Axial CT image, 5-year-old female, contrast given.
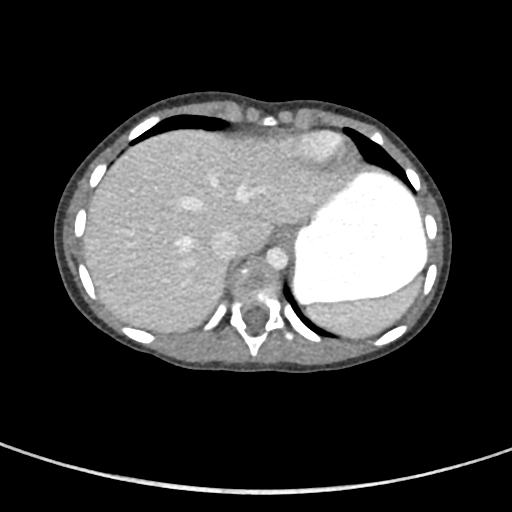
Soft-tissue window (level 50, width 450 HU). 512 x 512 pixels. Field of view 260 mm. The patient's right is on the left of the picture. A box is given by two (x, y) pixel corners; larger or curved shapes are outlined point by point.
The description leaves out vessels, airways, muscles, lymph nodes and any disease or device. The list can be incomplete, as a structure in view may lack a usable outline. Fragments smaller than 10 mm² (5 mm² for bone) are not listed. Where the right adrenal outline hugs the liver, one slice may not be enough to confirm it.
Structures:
| Structure | Location |
|---|---|
| Liver | outline (186, 130) (225, 138) (251, 138) (255, 140) (256, 150) (274, 162) (324, 174) (347, 173) (301, 221) (275, 226) (260, 248) (229, 261) (221, 294) (202, 322) (186, 331) (162, 332) (130, 325) (102, 303) (84, 258) (85, 233) (92, 200) (111, 167) (125, 153) (147, 140); 81.9 cm² |
| Right lung | outline (175, 116) (203, 116) (206, 118) (217, 119) (222, 122) (222, 125) (214, 129) (205, 129) (203, 127) (176, 127) (174, 129) (166, 129) (164, 131) (154, 133) (152, 135) (143, 137) (142, 136) (163, 120); 2.1 cm² |
| Spinal canal | (244, 308)-(267, 330) |
| Heart | outline (316, 130) (337, 132) (348, 138) (357, 149) (356, 162) (350, 168) (339, 172) (318, 171) (275, 160) (262, 153) (257, 146) (257, 141) (267, 135); 8.4 cm² |
| Esophagus | (274, 226)-(297, 242) |
| Left lung | outline (348, 129) (354, 130) (376, 144) (402, 170) (404, 178) (381, 165) (369, 161) (362, 154) (356, 142) (347, 133) (346, 131); 2.2 cm² |
| Stomach | outline (361, 168) (374, 168) (389, 174) (411, 194) (425, 235) (425, 263) (414, 278) (388, 295) (303, 305) (297, 300) (292, 285) (294, 243) (299, 227) (351, 172); 35.9 cm² |
| Spleen | outline (420, 276) (423, 278) (419, 290) (407, 308) (389, 325) (370, 335) (347, 337) (319, 324) (306, 311) (306, 308) (311, 305) (384, 298) (405, 288); 8.1 cm² |
| Bones | (75, 210)-(85, 235); (79, 266)-(94, 297); (90, 165)-(105, 186); (123, 328)-(153, 343); (129, 117)-(158, 139); (206, 305)-(225, 329); outline (236, 303) (240, 304) (239, 310) (241, 318) (245, 324) (244, 331) (250, 337) (253, 338) (258, 337) (264, 333) (266, 335) (264, 340) (259, 345) (257, 352) (254, 355) (251, 353) (249, 346) (237, 328) (231, 323) (232, 307); outline (263, 291) (279, 303) (279, 316) (283, 323) (281, 327) (270, 330) (266, 329) (266, 323) (270, 316) (270, 310) (268, 306) (258, 298) (258, 294); (264, 118)-(275, 125); outline (288, 305) (299, 320) (319, 338) (318, 341) (308, 339) (294, 328) (284, 312) (284, 309); (372, 133)-(382, 143); (376, 326)-(405, 345); (406, 169)-(419, 189); (424, 265)-(436, 293); (425, 216)-(436, 238) |
| Skin surface | outline (195, 92) (229, 92) (276, 102) (329, 102) (377, 120) (404, 143) (436, 185) (445, 204) (451, 231) (451, 256) (443, 293) (431, 317) (416, 335) (385, 355) (340, 369) (313, 372) (201, 370) (174, 365) (133, 349) (100, 330) (81, 313) (66, 291) (54, 248) (56, 212) (68, 181) (89, 153) (126, 120) (160, 101) |